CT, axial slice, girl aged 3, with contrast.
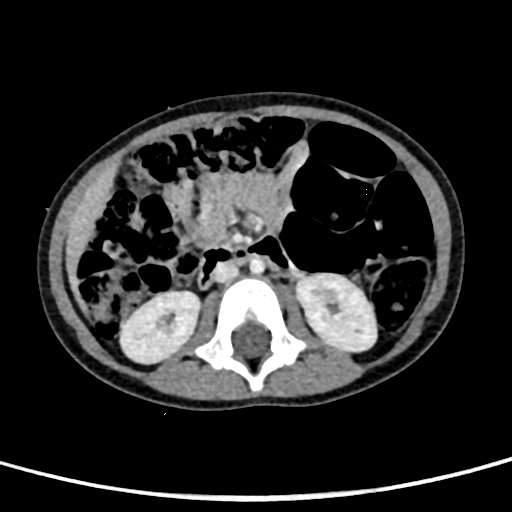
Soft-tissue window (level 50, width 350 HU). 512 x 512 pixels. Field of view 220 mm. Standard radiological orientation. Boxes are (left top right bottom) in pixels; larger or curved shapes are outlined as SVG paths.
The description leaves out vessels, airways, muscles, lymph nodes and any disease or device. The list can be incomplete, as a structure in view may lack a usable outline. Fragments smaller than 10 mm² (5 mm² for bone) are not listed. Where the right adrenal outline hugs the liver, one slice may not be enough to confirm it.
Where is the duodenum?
Outline M269 232L274 234L279 240L290 263V270L287 273L277 270L264 258H252L242 264L220 263L215 268L210 284L204 289L199 286L198 278L202 262V252L206 248L215 246L229 248L245 246Z.
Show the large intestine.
Outline M120 188H127L139 197L159 193L171 211L181 240L198 254L199 265L190 277L177 275L169 289L146 296L126 317L117 335L107 341L98 335L90 320L76 286L75 271L102 205L111 193Z; outline M233 114L297 116L305 121L307 134L309 128L319 121L348 124L370 132L394 151L398 166L406 170L419 186L434 228L428 256L427 288L417 309L399 331L393 334L382 332L370 301L369 285L359 271L349 274L300 271L282 245L278 232L290 208L289 188L295 172L308 156L305 136L273 170L246 174L204 172L195 180L181 179L161 186L146 182L127 183L124 170L131 153L140 145L168 133Z.
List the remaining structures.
- Spinal canal: (236 325 267 355)
- Liver: outline M115 162H117V166L109 189L95 214L73 268V282L85 310L84 312L74 295L68 277L66 262L68 231L78 205L88 189L103 171Z
- Gallbladder: (135 184 148 195)
- Small intestine: outline M304 140L307 153L292 174L287 189L289 206L275 231L266 230V222L260 214L234 207L225 220L232 245L199 247L188 236L162 193L167 186L181 181L194 182L204 174H277L292 150Z
- Right kidney: outline M180 290L190 291L200 301L195 327L190 337L182 346L160 361L143 364L130 359L123 352L119 342L122 328L129 317L150 299L163 293Z
- Left kidney: outline M315 274L341 276L363 294L372 311L377 331L376 340L369 348L355 352L339 349L324 341L312 328L295 289L302 278Z
- Bones: outline M245 279L262 281L271 289L288 333L305 344L292 363H284L267 373L261 388L256 390L252 389L250 382L240 373L223 366L217 369L196 352L216 334L220 308L227 290Z with a hole M243 321H260L272 332L271 349L274 353L255 377L230 357L233 351L231 331Z
- Skin surface: outline M272 90L317 94L357 106L413 138L439 164L457 197L465 235L461 288L447 324L428 350L396 375L354 395L319 405L193 411L146 401L101 381L65 349L44 311L37 252L42 224L53 198L86 157L123 130L157 112L210 96Z